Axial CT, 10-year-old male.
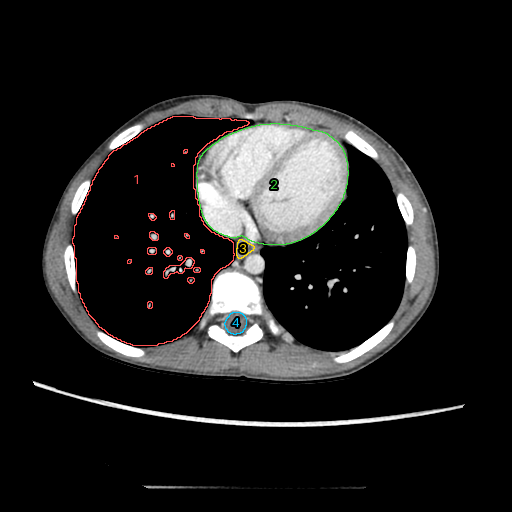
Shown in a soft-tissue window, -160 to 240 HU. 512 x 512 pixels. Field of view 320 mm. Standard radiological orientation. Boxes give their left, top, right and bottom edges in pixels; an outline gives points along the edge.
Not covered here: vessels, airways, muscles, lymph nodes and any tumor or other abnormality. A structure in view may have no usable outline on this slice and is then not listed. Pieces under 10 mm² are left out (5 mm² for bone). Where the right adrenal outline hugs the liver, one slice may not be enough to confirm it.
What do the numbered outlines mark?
1: right lung
2: heart
3: esophagus
4: vertebral canal
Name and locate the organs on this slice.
Right lung: outline (172, 116) (230, 118) (249, 122) (208, 143) (197, 154) (193, 166) (193, 187) (199, 215) (212, 232) (233, 242) (234, 255) (233, 260) (214, 275) (207, 306) (186, 333) (157, 345) (132, 345) (99, 327) (80, 298) (72, 243) (74, 225) (92, 180) (108, 155) (147, 128) with a hole (187, 257) (194, 261) (190, 268) (185, 267) (181, 273) (170, 273) (166, 278) (163, 276) (167, 267) (180, 265)
Heart: outline (270, 123) (325, 132) (339, 143) (347, 161) (347, 184) (337, 209) (316, 231) (286, 244) (263, 244) (241, 235) (234, 238) (218, 233) (205, 221) (198, 200) (196, 172) (202, 153) (228, 134)
Vertebral canal: left=224, top=312, right=246, bottom=334
Esophagus: left=236, top=239, right=254, bottom=258
Left lung: outline (349, 147) (370, 158) (391, 187) (407, 238) (403, 290) (393, 314) (372, 335) (346, 349) (319, 349) (297, 339) (268, 306) (264, 297) (266, 260) (261, 252) (264, 248) (285, 248) (301, 242) (330, 221) (348, 198) with a hole (326, 277) (340, 279) (334, 285) (329, 299) (325, 284)
Bone: left=64, top=246, right=75, bottom=288; outline (84, 182) (88, 182) (87, 191) (79, 208) (74, 213) (71, 207) (72, 202) (78, 188); outline (99, 332) (105, 334) (118, 342) (139, 349) (143, 352) (143, 354) (140, 356) (128, 356) (116, 351) (105, 344) (100, 339) (98, 335); outline (134, 126) (140, 127) (136, 134) (116, 147) (110, 147) (111, 143) (116, 137) (122, 132); outline (254, 324) (256, 324) (262, 331) (262, 336) (253, 343) (244, 346) (237, 351) (234, 351) (226, 345) (214, 339) (208, 333) (209, 328) (215, 325) (221, 328) (229, 336) (243, 336); left=210, top=272, right=261, bottom=313; left=270, top=321, right=277, bottom=332; outline (390, 323) (392, 324) (392, 327) (387, 335) (372, 348) (356, 358) (346, 362) (339, 362) (335, 359) (355, 349); outline (350, 131) (370, 145) (377, 155) (375, 157) (368, 155) (348, 140) (346, 138) (346, 134); outline (399, 194) (402, 194) (412, 207) (413, 219) (409, 224) (406, 222) (400, 211) (397, 199); left=406, top=247, right=416, bottom=281
Body surface (skin): outline (196, 94) (223, 96) (243, 102) (292, 100) (342, 112) (381, 137) (415, 177) (429, 205) (437, 236) (439, 268) (435, 290) (414, 325) (390, 349) (362, 369) (339, 379) (318, 383) (210, 379) (149, 371) (115, 361) (94, 348) (53, 301) (42, 271) (43, 246) (58, 202) (73, 176) (121, 127) (144, 110) (165, 100)